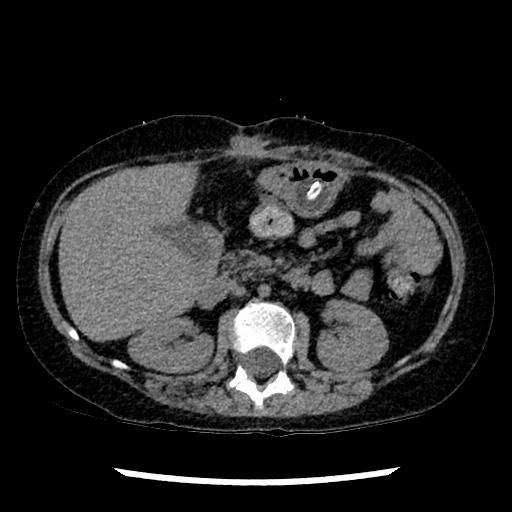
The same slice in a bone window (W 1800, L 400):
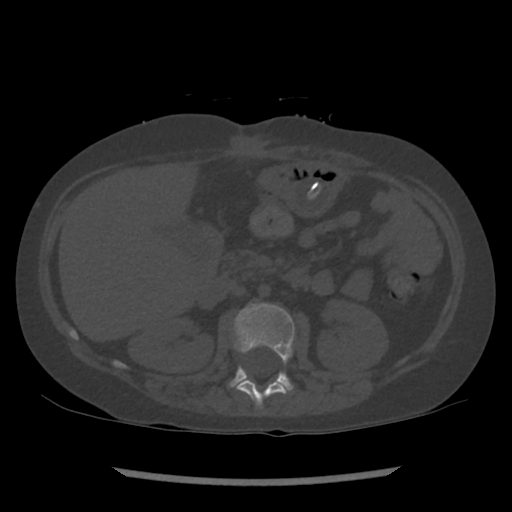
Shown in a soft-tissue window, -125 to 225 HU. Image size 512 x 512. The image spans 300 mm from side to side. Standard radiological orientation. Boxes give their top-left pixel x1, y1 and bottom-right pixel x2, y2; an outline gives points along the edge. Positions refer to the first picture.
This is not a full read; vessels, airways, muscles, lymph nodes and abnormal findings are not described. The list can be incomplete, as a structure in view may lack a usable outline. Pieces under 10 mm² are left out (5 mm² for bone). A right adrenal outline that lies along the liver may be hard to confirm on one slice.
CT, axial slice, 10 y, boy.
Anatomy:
| Label | Position |
|---|---|
| Liver | outline [180, 165, 192, 166, 197, 172, 185, 211, 153, 221, 147, 227, 163, 244, 192, 265, 196, 281, 193, 303, 127, 335, 107, 341, 88, 338, 68, 310, 60, 278, 60, 239, 68, 212, 88, 188, 105, 178, 141, 168] |
| Right kidney | outline [181, 316, 191, 319, 192, 329, 188, 334, 182, 334, 175, 338, 171, 345, 186, 344, 202, 332, 208, 333, 213, 339, 213, 350, 204, 366, 187, 373, 173, 373, 148, 367, 130, 356, 128, 342, 133, 335, 159, 322] |
| Gallbladder | outline [182, 217, 195, 223, 205, 234, 210, 247, 210, 257, 207, 261, 196, 262, 182, 255, 156, 236, 149, 227, 151, 224, 156, 222] |
| Duodenum | outline [201, 221, 211, 225, 224, 239, 224, 246, 219, 257, 216, 274, 218, 276, 227, 274, 234, 280, 233, 287, 209, 309, 202, 307, 198, 301, 198, 281, 194, 269, 197, 265, 207, 264, 212, 255, 211, 243, 199, 223]; outline [293, 268, 303, 268, 306, 271, 311, 279, 311, 284, 309, 288, 299, 287, 281, 278, 282, 274] |
| Pancreas | outline [227, 248, 240, 248, 253, 252, 256, 255, 255, 264, 264, 272, 262, 277, 260, 279, 253, 281, 239, 281, 228, 272, 218, 273, 218, 266, 222, 254] |
| Stomach | x1=236 y1=199 x2=246 y2=208; outline [294, 162, 328, 164, 345, 173, 343, 183, 332, 204, 317, 217, 299, 215, 280, 197, 257, 181, 259, 173, 263, 170] |
| Spinal canal | outline [258, 349, 266, 349, 270, 351, 277, 360, 276, 369, 269, 375, 262, 377, 255, 376, 250, 373, 245, 365, 246, 356, 250, 352] |
| Large intestine | outline [262, 190, 265, 190, 277, 197, 290, 211, 294, 220, 294, 228, 289, 235, 282, 238, 260, 238, 253, 235, 249, 230, 248, 218, 258, 203, 258, 196]; outline [386, 252, 391, 253, 393, 261, 397, 265, 409, 270, 416, 271, 421, 276, 421, 282, 415, 294, 409, 301, 396, 302, 388, 295, 388, 288, 380, 264, 380, 259, 382, 255] |
| Small intestine | outline [350, 211, 357, 211, 361, 215, 359, 222, 355, 226, 350, 228, 336, 227, 325, 233, 318, 233, 315, 235, 315, 243, 311, 247, 305, 247, 298, 243, 298, 234, 304, 228, 311, 227, 320, 222, 335, 218, 341, 214]; outline [324, 269, 329, 269, 331, 271, 334, 288, 333, 291, 327, 295, 318, 295, 314, 293, 312, 290, 313, 277, 317, 272]; outline [364, 268, 367, 268, 372, 272, 372, 284, 367, 299, 364, 301, 359, 301, 353, 297, 341, 293, 340, 291, 342, 287, 350, 278, 353, 272]; outline [391, 187, 408, 195, 435, 225, 442, 245, 442, 256, 436, 269, 429, 275, 399, 264, 388, 248, 370, 254, 361, 254, 355, 250, 361, 240, 374, 235, 378, 227, 391, 216, 391, 212, 380, 212, 371, 206, 372, 198, 378, 190, 387, 192] |
| Left kidney | outline [333, 299, 344, 299, 365, 306, 382, 321, 388, 335, 388, 346, 383, 356, 372, 366, 361, 371, 340, 372, 329, 369, 318, 358, 316, 352, 318, 335, 322, 330, 330, 329, 321, 318, 322, 311] |
| Spleen | x1=421 y1=278 x2=434 y2=292 |
| Bones | outline [239, 367, 245, 372, 247, 376, 246, 378, 255, 384, 256, 389, 259, 392, 262, 392, 267, 387, 268, 384, 272, 383, 280, 372, 285, 374, 292, 388, 290, 390, 287, 390, 284, 394, 281, 392, 276, 392, 265, 396, 262, 399, 261, 404, 258, 405, 248, 394, 237, 389, 235, 386, 230, 385, 230, 383, 236, 376, 236, 372]; outline [263, 303, 283, 309, 291, 318, 293, 325, 291, 354, 285, 362, 272, 348, 265, 344, 256, 345, 244, 352, 239, 348, 239, 336, 235, 326, 236, 317, 246, 307, 250, 307, 252, 304] |
| Skin surface | outline [177, 114, 205, 114, 244, 124, 300, 116, 331, 127, 398, 138, 418, 147, 443, 167, 460, 187, 479, 221, 491, 257, 495, 286, 493, 317, 483, 350, 467, 377, 447, 399, 415, 417, 344, 431, 205, 433, 170, 425, 139, 425, 121, 421, 73, 394, 52, 376, 30, 349, 18, 313, 16, 268, 30, 212, 48, 182, 80, 152, 126, 128] |